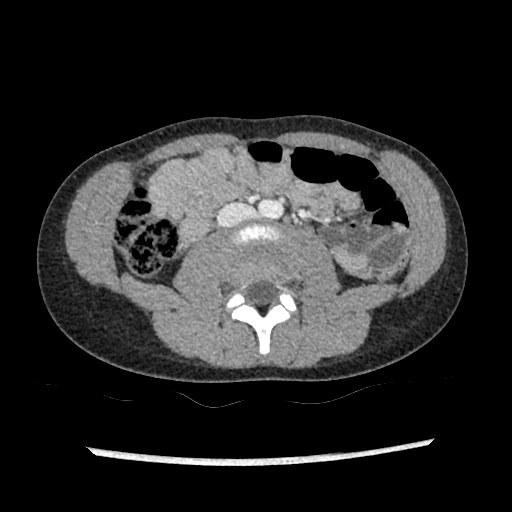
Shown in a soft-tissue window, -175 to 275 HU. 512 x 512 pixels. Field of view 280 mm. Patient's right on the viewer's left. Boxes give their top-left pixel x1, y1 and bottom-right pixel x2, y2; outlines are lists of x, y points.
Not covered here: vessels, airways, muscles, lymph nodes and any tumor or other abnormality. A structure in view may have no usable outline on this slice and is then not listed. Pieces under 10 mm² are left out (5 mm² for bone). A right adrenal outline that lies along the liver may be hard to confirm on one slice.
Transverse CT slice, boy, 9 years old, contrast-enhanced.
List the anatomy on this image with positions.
| Label | Position |
|---|---|
| Large bowel | outline [138, 183, 147, 186, 147, 196, 153, 207, 149, 215, 156, 219, 166, 217, 171, 219, 179, 231, 177, 254, 149, 279, 142, 279, 129, 271, 112, 241, 118, 211, 134, 185]; outline [410, 241, 411, 259, 405, 270, 391, 281, 385, 283, 378, 283, 378, 274, 385, 267, 401, 256] |
| Small bowel | outline [255, 139, 357, 153, 370, 159, 402, 199, 407, 211, 411, 235, 398, 257, 384, 265, 372, 279, 351, 275, 334, 261, 316, 228, 320, 223, 342, 222, 343, 216, 324, 217, 305, 207, 293, 209, 284, 196, 262, 196, 258, 193, 223, 204, 217, 212, 212, 231, 180, 254, 178, 223, 167, 215, 155, 217, 151, 214, 154, 205, 146, 180, 148, 174, 172, 157, 187, 159, 212, 146] |
| Bone | outline [236, 294, 240, 295, 243, 298, 243, 302, 253, 308, 262, 317, 264, 317, 273, 307, 280, 303, 280, 297, 283, 294, 289, 295, 293, 300, 295, 307, 290, 312, 289, 316, 271, 329, 269, 336, 269, 350, 266, 353, 262, 353, 260, 351, 258, 334, 255, 329, 247, 322, 241, 321, 232, 316, 233, 310, 228, 303]; x1=240 y1=226 x2=274 y2=240 |
| Body surface (skin) | outline [296, 115, 345, 120, 401, 140, 425, 155, 447, 181, 463, 220, 467, 267, 459, 302, 433, 338, 394, 363, 352, 377, 324, 381, 201, 383, 161, 379, 116, 367, 86, 352, 62, 332, 42, 297, 37, 273, 37, 245, 46, 210, 60, 185, 75, 168, 102, 150, 176, 122, 206, 117] |